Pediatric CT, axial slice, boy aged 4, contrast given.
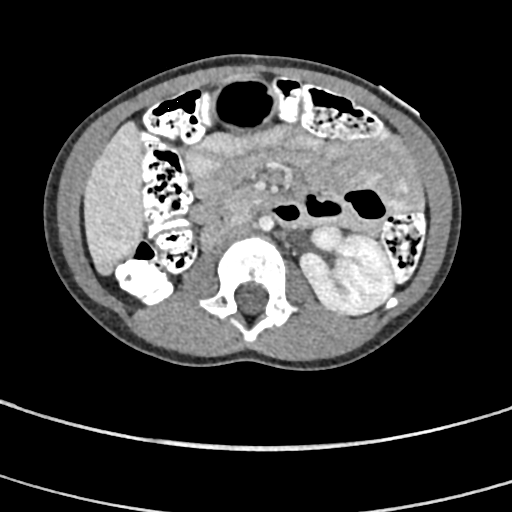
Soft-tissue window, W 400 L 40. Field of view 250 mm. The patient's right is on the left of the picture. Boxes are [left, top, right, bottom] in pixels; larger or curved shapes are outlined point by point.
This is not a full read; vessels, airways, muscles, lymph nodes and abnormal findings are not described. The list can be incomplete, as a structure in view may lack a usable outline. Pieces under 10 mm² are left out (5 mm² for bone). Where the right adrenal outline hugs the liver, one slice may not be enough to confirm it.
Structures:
| Label | Position |
|---|---|
| Liver | outline 130,123 135,126 141,143 139,204 142,232 133,247 106,274 98,270 90,251 84,213 85,188 97,159 121,127 |
| Large bowel | outline 195,86 215,90 210,104 215,122 194,145 187,145 178,136 173,140 163,136 161,139 177,146 187,173 193,201 186,217 197,227 197,253 186,270 171,274 174,290 161,301 149,305 122,289 115,276 118,262 134,249 145,230 141,205 143,143 139,131 146,128 142,116 152,105; outline 274,76 318,86 358,102 379,118 388,129 389,136 382,140 337,140 311,133 278,118 279,100 272,87; [381, 210, 426, 284] |
| Small bowel | outline 280,124 340,143 380,143 392,134 398,134 411,154 421,180 422,208 386,216 377,237 331,223 305,227 301,223 305,208 292,190 293,169 281,161 270,160 249,184 224,195 202,224 190,219 190,209 201,200 194,195 194,182 186,167 187,150 215,132 239,136 |
| Duodenum | outline 241,189 252,189 276,198 295,201 300,204 303,209 302,217 296,223 282,224 259,203 251,199 238,199 228,205 231,212 231,221 225,233 212,247 203,250 201,247 201,235 207,221 223,198 |
| Stomach | outline 252,78 258,78 268,84 275,96 277,104 271,118 253,131 236,129 219,121 212,110 218,88 229,80 |
| Vertebral canal | [236, 285, 268, 313] |
| Left kidney | outline 321,225 337,227 344,237 350,234 368,236 382,247 393,275 393,290 383,303 360,315 339,313 322,304 299,262 301,255 313,252 330,268 335,266 336,256 317,247 310,239 313,229 |
| Bone | outline 246,239 267,242 279,253 285,269 285,300 295,308 282,324 265,327 251,341 245,339 242,331 232,320 246,331 250,331 267,317 269,293 262,283 239,283 233,291 236,310 223,318 200,304 201,300 213,298 220,290 218,267 224,254 233,244; [386, 298, 397, 307] |
| Body surface (skin) | outline 227,54 309,60 339,68 381,86 419,114 451,161 459,188 461,220 455,254 447,275 432,299 401,331 353,362 329,369 301,371 251,362 194,367 164,361 130,347 98,324 70,294 52,263 44,232 44,194 54,161 72,132 96,109 135,84 182,64 |